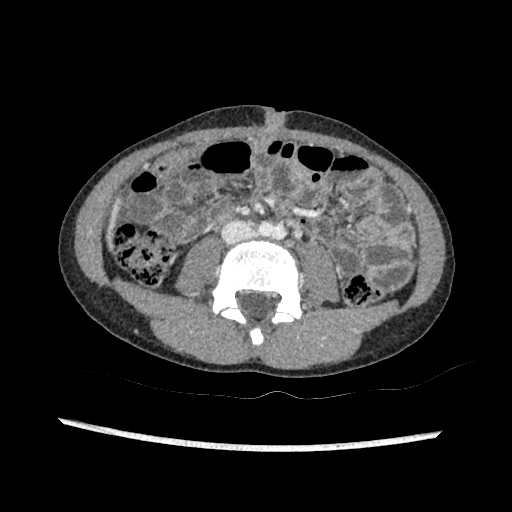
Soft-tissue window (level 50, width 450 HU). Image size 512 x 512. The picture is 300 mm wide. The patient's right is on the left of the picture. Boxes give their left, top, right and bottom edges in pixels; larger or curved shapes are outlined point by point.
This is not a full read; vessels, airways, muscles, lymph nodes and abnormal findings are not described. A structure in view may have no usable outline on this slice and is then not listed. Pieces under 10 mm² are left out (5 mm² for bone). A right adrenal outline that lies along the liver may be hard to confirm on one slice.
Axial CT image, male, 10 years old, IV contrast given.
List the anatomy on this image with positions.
[{"structure": "liver", "location": ["left=107, top=196, right=119, bottom=248"]},
{"structure": "large intestine", "location": ["outline (127, 220) (132, 222) (140, 232) (148, 227) (163, 232) (172, 239) (175, 245) (175, 252) (165, 275) (154, 288) (142, 285) (123, 269) (114, 258) (113, 230) (117, 224)", "outline (204, 142) (206, 144) (201, 153) (196, 158) (185, 163) (171, 177) (164, 178) (153, 171) (153, 162) (164, 154) (184, 146)", "left=252, top=137, right=272, bottom=149", "left=342, top=273, right=384, bottom=307"]},
{"structure": "small intestine", "location": ["outline (222, 140) (244, 140) (257, 151) (275, 140) (293, 141) (324, 146) (338, 156) (352, 154) (369, 161) (399, 189) (415, 230) (411, 244) (413, 271) (406, 283) (397, 289) (385, 290) (371, 282) (363, 271) (343, 275) (327, 247) (299, 224) (297, 217) (327, 215) (332, 218) (336, 230) (345, 229) (357, 240) (365, 242) (356, 228) (356, 220) (367, 215) (370, 209) (366, 205) (351, 205) (338, 189) (311, 207) (296, 203) (283, 206) (256, 189) (254, 175) (250, 172) (239, 179) (224, 182) (205, 196) (209, 202) (229, 197) (235, 213) (185, 243) (179, 243) (152, 225) (118, 218) (120, 204) (128, 195) (131, 180) (138, 173) (148, 170) (160, 179) (173, 179) (184, 166) (198, 159) (208, 144)"]},
{"structure": "skeleton", "location": ["outline (253, 240) (278, 245) (294, 260) (300, 297) (299, 318) (295, 317) (290, 322) (272, 321) (281, 300) (281, 296) (274, 291) (242, 289) (235, 293) (237, 308) (245, 320) (244, 323) (224, 317) (222, 310) (215, 313) (212, 309) (212, 292) (218, 284) (219, 269) (226, 255) (238, 244)", "left=250, top=328, right=263, bottom=344"]},
{"structure": "outer skin contour", "location": ["outline (248, 104) (312, 112) (343, 122) (395, 155) (431, 190) (451, 233) (453, 280) (439, 315) (415, 342) (375, 363) (318, 377) (277, 377) (251, 371) (203, 371) (168, 361) (127, 343) (95, 321) (75, 299) (62, 275) (58, 244) (64, 217) (87, 181) (114, 156) (149, 136) (208, 110)"]}]